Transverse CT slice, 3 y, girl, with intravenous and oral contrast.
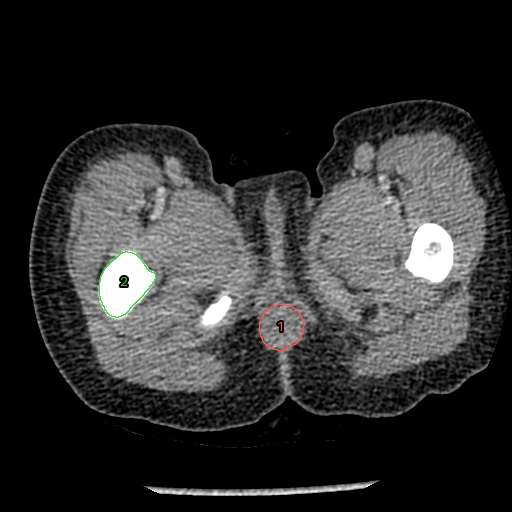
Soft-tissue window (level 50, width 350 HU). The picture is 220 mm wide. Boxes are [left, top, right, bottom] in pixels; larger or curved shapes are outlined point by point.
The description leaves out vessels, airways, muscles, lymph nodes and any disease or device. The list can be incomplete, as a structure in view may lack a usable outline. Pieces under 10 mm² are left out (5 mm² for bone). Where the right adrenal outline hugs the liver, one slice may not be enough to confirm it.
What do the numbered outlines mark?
1: rectum
2: right proximal femur
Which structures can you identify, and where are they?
Right proximal femur: outline 125,251 136,254 146,267 155,273 155,279 125,314 115,317 109,315 102,305 99,296 99,281 104,268 120,253
Rectum: outline 277,304 285,304 295,308 300,313 304,323 300,339 295,344 288,346 282,351 267,346 262,341 259,332 260,318 268,308
Left proximal femur: outline 427,222 443,228 450,235 453,242 453,259 451,266 447,274 439,281 430,281 423,276 416,277 405,265 410,254 415,231 420,225
Other bones: [202, 295, 231, 325]
Outer skin contour: outline 410,99 446,102 469,117 489,152 510,207 511,271 507,299 510,304 493,349 476,374 457,388 386,419 362,420 292,409 255,425 212,434 188,433 105,415 86,405 75,394 55,366 40,334 28,271 30,236 42,187 52,165 73,140 109,124 164,124 191,134 204,148 215,169 226,178 280,170 308,171 321,159 336,127 346,116 371,106